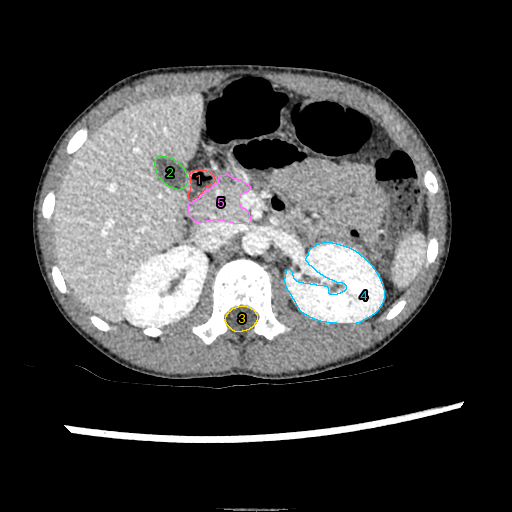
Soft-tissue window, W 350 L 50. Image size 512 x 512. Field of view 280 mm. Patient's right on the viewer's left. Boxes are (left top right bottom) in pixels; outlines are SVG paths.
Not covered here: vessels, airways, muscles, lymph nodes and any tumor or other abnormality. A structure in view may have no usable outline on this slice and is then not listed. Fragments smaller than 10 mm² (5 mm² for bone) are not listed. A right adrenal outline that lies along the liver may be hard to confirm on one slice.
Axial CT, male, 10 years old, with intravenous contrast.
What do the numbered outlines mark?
1: duodenum
2: gallbladder
3: spinal canal
4: left kidney
5: pancreas
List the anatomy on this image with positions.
- Liver: outline M185 93H196L202 101L195 149L186 163L165 154H157L152 160L156 177L171 190L185 193V222L171 243L134 269L123 295V320L109 321L78 298L60 269L54 243V218L60 188L75 156L106 121L135 104Z
- Right kidney: outline M184 245L198 248L205 254L208 262L201 293L194 307L186 316L170 324L153 327L132 324L126 318L124 305L134 273L152 257Z
- Gallbladder: outline M158 156H166L172 158L184 168L187 176V183L183 188L176 189L170 187L159 178L154 166V161Z
- Duodenum: outline M194 170L209 171L213 174L215 181L207 186L197 197L194 199H189L187 196L191 185L189 174Z
- Pancreas: outline M225 174L245 182L251 188L239 196L240 205L249 212V223H233L217 219L201 222L194 221L188 213V203L196 200L218 181L220 175Z
- Large intestine: outline M247 76L265 78L275 90L288 96L282 110L281 126L276 132L268 135L234 141L224 146L217 145L209 139L204 130L207 98L220 93L232 81Z; outline M304 97L334 100L355 108L371 121L373 125L371 137L353 157L334 158L310 151L296 140L288 119L294 102Z; outline M395 149L406 151L412 158L419 176L422 203L416 229L402 237L395 245L388 280L380 271L386 195L376 183L374 164L378 158L387 156Z
- Spinal canal: outline M238 306L250 307L257 314L256 322L249 329L242 331H234L226 324L224 320L228 311Z
- Small intestine: outline M273 135L286 136L304 150L336 160L355 158L374 138L386 144L388 153L380 155L372 163L373 182L384 196L381 246L376 262L356 248L338 241H317L305 250L299 238L281 226L268 206V192L265 189L256 191L250 176L233 166L230 155L234 144Z with a hole M291 210H319L322 220L308 225L294 217Z
- Left kidney: outline M322 242H332L355 250L375 269L383 285L384 299L374 314L356 323H336L314 319L299 310L285 286L287 269L292 271L293 277L299 282L327 286L330 294L339 293L346 288L343 283L317 272L305 260L309 249Z
- Spleen: outline M416 231H421L425 240L426 247L424 260L417 275L411 283L405 287L399 288L395 286L392 279V270L396 248L401 240Z
- Bones: (42 193 55 218); (51 266 66 292); (67 130 86 153); (91 316 109 330); (144 327 161 336); outline M240 259L257 264L269 276L272 312L285 328L271 339L256 333L254 327L259 314L251 306L240 303L232 306L224 314L226 330L210 343H206L194 333L193 328L204 324L211 317L213 285L221 268L227 263Z; (386 300 405 319); (424 171 438 193); (426 239 438 262)
- Skin surface: outline M204 65L309 68L361 80L386 94L415 124L432 150L449 195L451 234L447 258L422 308L387 344L369 357L332 371L291 379H163L129 369L103 354L74 329L55 304L38 264L33 237L36 190L54 145L83 110L120 80L156 68Z